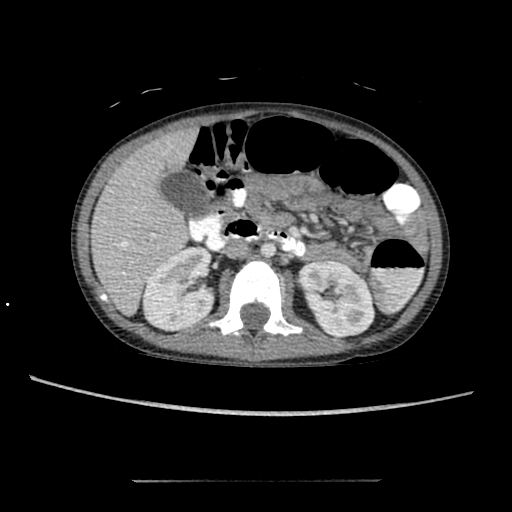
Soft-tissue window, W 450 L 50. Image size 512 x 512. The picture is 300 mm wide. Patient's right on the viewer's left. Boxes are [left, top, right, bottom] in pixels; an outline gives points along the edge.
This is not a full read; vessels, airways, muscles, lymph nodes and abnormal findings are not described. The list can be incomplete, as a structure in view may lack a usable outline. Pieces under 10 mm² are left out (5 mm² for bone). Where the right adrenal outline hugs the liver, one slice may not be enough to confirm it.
Axial CT image, 7 y, boy, IV contrast given.
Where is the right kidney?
Outline 198,246 211,255 208,274 198,278 186,290 191,292 202,284 207,284 214,296 209,312 201,320 178,330 167,331 152,325 143,312 147,280 169,258 186,248; 15.2 cm².
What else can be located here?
- Liver: outline 190,127 198,130 185,161 178,169 164,171 157,183 161,197 182,217 187,239 151,270 135,311 127,315 116,307 94,266 91,232 96,206 108,182 127,158 167,134; 37.8 cm²
- Gallbladder: outline 175,171 186,171 192,174 207,191 209,200 207,212 204,216 193,218 186,215 160,190 161,179 166,174; 5.7 cm²
- Large intestine: outline 273,115 305,118 340,134 375,144 397,164 397,180 379,195 353,198 335,191 314,172 280,175 244,171 239,177 245,184 245,201 242,208 227,217 220,226 219,232 225,242 223,247 214,251 201,241 191,241 187,221 204,218 210,211 210,192 201,177 187,164 200,128 211,122 234,118 254,120; outline 389,237 400,237 411,242 422,255 425,261 425,270 419,286 410,299 395,313 385,315 378,312 374,305 369,280 369,260 374,246 380,240; 58.5 cm²
- Duodenum: outline 232,218 248,218 287,232 304,243 306,250 302,256 298,256 282,249 268,239 255,239 249,242 241,238 226,239 222,235 221,229 222,226; 5.3 cm²
- Spinal canal: outline 249,302 258,302 267,306 269,310 269,317 264,324 252,327 247,325 242,320 239,312 240,309 243,305
- Small intestine: outline 247,173 266,176 312,174 331,191 354,200 372,200 399,182 410,184 425,215 427,253 424,255 407,236 387,234 378,238 371,247 364,277 341,260 303,261 309,246 331,241 362,262 366,248 378,233 370,223 353,223 331,210 322,214 312,210 301,211 286,227 251,217 244,212 248,192 244,175; 27.9 cm²
- Left kidney: outline 316,261 335,261 345,264 365,281 374,311 373,320 366,329 354,335 339,337 325,331 318,323 299,277 299,272 305,265; 14.5 cm²
- Bones: outline 252,261 264,262 277,276 282,300 281,315 288,324 301,328 300,332 284,335 266,331 263,327 269,319 270,309 256,299 241,306 239,313 242,327 236,331 237,334 233,332 223,334 217,325 210,325 211,322 222,319 228,312 234,279
- Skin surface: outline 229,102 295,104 345,114 385,135 425,173 445,214 449,262 443,288 432,311 403,344 379,355 315,367 194,363 154,357 126,345 93,312 78,283 70,246 74,208 88,175 110,148 135,130 177,112